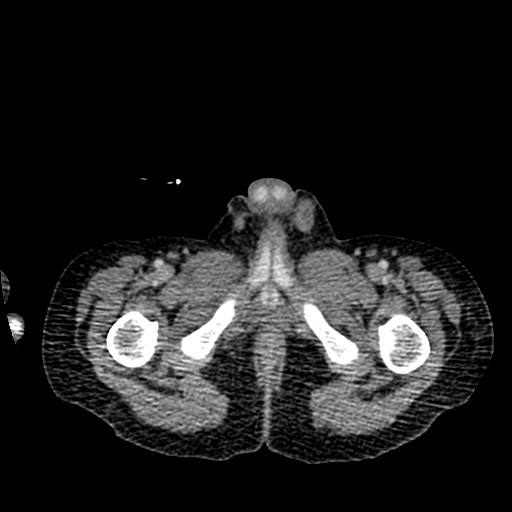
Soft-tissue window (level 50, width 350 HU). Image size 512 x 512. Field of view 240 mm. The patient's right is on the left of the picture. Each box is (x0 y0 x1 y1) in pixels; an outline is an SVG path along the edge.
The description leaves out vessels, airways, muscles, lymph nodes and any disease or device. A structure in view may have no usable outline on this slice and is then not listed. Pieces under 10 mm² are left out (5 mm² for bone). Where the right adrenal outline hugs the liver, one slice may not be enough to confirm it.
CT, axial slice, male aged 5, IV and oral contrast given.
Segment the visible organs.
Right proximal femur: (106 311 158 367). The left proximal femur is at (379 316 429 372). Other bones: outline M229 300H232L234 302V314L231 320L217 336L209 351L199 359L187 355L181 348L182 340L206 324L214 316L217 310Z; outline M306 304H311L314 306L331 328L355 345L357 348V356L354 359H352L348 363L342 364L333 361L330 358L322 341L310 327L304 316V306Z. Skin surface at outline M263 179L280 180L309 193L320 204L332 225L344 235L385 234L441 248L461 262L479 286L493 328V344L485 367L471 392L459 405L408 443L369 459L335 463H307L268 451L226 459L171 456L124 440L95 416L60 398L50 386L42 361V327L54 287L74 258L90 248L117 240L203 234L217 221L233 195Z.